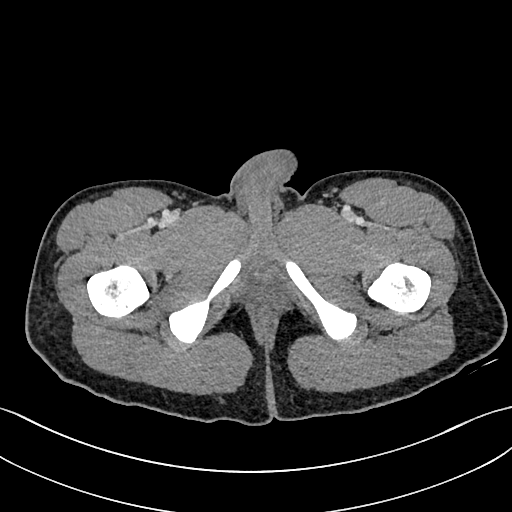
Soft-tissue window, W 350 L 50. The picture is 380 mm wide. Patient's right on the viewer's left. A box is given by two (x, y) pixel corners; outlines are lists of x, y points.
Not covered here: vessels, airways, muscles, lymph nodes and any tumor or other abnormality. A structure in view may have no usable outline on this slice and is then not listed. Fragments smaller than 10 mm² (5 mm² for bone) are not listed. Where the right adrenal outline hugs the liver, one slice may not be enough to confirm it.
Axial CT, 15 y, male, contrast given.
On this slice:
The right proximal femur is at (87, 265)-(149, 317). Left proximal femur: (368, 263)-(430, 312). Other bones: outline (233, 260) (237, 260) (239, 262) (239, 271) (225, 287) (209, 300) (208, 311) (204, 324) (195, 339) (190, 343) (183, 342) (178, 339) (170, 329) (169, 317) (171, 314) (193, 303) (205, 300) (226, 266); outline (288, 262) (293, 262) (301, 270) (311, 286) (327, 302) (355, 316) (356, 325) (354, 330) (347, 337) (335, 339) (328, 334) (316, 308) (290, 277) (286, 267). Skin surface: outline (275, 149) (285, 150) (293, 156) (295, 169) (291, 182) (299, 190) (305, 190) (329, 176) (358, 170) (409, 172) (444, 188) (467, 219) (483, 272) (507, 316) (507, 331) (495, 351) (483, 361) (411, 397) (382, 407) (348, 415) (248, 425) (227, 420) (192, 421) (144, 407) (108, 401) (60, 378) (33, 350) (26, 336) (25, 315) (34, 262) (49, 221) (71, 196) (92, 186) (124, 180) (164, 180) (207, 194) (219, 194) (229, 186) (245, 162) (257, 154).